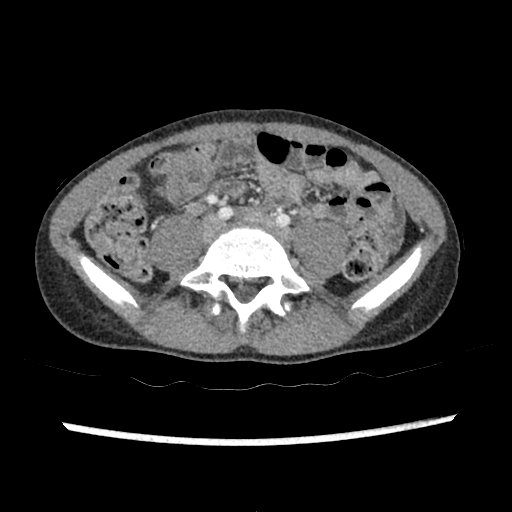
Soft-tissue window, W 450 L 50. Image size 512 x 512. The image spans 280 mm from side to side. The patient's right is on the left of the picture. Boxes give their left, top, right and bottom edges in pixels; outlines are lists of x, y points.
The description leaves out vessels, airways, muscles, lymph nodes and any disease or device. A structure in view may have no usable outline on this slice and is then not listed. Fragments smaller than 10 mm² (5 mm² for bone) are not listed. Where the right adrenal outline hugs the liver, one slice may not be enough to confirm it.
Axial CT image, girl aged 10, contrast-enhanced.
On this slice:
| Organ or tissue | Where |
|---|---|
| Large bowel | outline (130, 171) (136, 173) (141, 180) (139, 191) (149, 212) (143, 232) (143, 250) (153, 268) (153, 276) (144, 282) (125, 277) (101, 261) (86, 240) (83, 229) (86, 215) (103, 193) (120, 176); left=342, top=229, right=388, bottom=282 |
| Small bowel | outline (260, 130) (272, 131) (295, 141) (343, 148) (354, 155) (364, 168) (377, 172) (396, 194) (403, 209) (403, 233) (398, 252) (391, 253) (381, 235) (369, 225) (353, 235) (331, 220) (304, 218) (282, 205) (272, 207) (250, 223) (240, 223) (234, 219) (232, 201) (227, 195) (207, 196) (205, 211) (193, 214) (155, 192) (158, 176) (149, 168) (149, 162) (157, 153) |
| Bone | outline (82, 256) (87, 258) (105, 274) (118, 283) (129, 293) (137, 305) (135, 306) (126, 301) (120, 304) (117, 303) (100, 290) (90, 280) (82, 267) (80, 262); outline (235, 228) (258, 229) (272, 236) (283, 248) (292, 269) (309, 288) (281, 296) (283, 315) (275, 313) (267, 304) (262, 304) (249, 315) (243, 330) (239, 315) (224, 290) (215, 297) (205, 290) (197, 290) (180, 282) (200, 265) (210, 246) (222, 234) with a hole (220, 274) (246, 278) (268, 275) (274, 282) (244, 304) (217, 278); outline (418, 247) (420, 248) (419, 261) (407, 281) (375, 307) (367, 310) (362, 306) (354, 308) (352, 307) (356, 301) (394, 272) |
| Body surface (skin) | outline (232, 108) (290, 109) (327, 118) (389, 148) (431, 181) (453, 217) (459, 237) (460, 259) (451, 298) (443, 313) (427, 330) (392, 347) (305, 363) (272, 364) (199, 361) (157, 352) (104, 347) (80, 339) (56, 320) (38, 285) (35, 245) (42, 218) (57, 193) (81, 170) (141, 134) (188, 116) |